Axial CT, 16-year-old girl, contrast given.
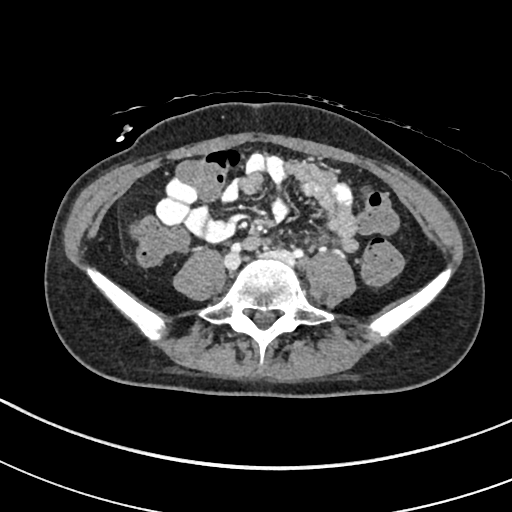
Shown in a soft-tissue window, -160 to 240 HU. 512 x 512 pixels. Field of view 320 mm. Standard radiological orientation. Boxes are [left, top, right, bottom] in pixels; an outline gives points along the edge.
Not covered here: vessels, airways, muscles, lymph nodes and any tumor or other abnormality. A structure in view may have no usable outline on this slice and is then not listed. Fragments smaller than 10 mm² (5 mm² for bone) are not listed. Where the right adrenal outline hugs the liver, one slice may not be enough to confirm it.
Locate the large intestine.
At [128, 214, 191, 267]; outline 227,148 238,149 241,152 242,160 237,167 227,172 218,197 213,201 204,202 199,198 198,191 195,187 177,177 175,167 185,160 201,159 209,152; outline 365,186 373,186 390,199 391,208 399,217 399,228 394,233 382,236 402,254 406,263 393,279 379,286 363,281 360,273 360,259 366,245 373,237 381,235 376,232 361,235 357,232 357,214 364,208 365,204 365,196 361,189.
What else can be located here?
- Small intestine: outline 174,176 196,190 196,199 189,206 191,209 205,205 211,217 215,220 226,220 236,213 245,213 249,217 239,219 235,227 235,233 217,243 210,243 201,239 182,223 164,224 156,215 155,207 166,196 166,184; outline 254,152 268,153 284,160 304,160 332,171 339,182 345,182 352,195 353,214 356,218 354,238 359,248 352,253 344,250 338,238 327,228 325,213 320,204 312,196 303,195 291,175 285,177 280,184 282,199 290,212 278,224 274,222 270,203 278,194 274,181 265,170 261,172 264,178 261,191 247,195 239,189 235,200 223,203 221,195 233,178 245,174 246,162; [242, 236, 271, 250]
- Bones: outline 88,270 99,273 139,304 155,314 163,323 156,331 159,336 156,339 152,339 146,335 139,325 118,307 92,279 88,273; outline 260,259 277,260 288,266 306,301 312,307 333,316 319,324 301,322 291,331 279,333 266,345 261,361 259,345 249,334 236,331 228,322 215,323 200,315 206,308 218,304 240,273 with a hole 245,307 277,308 285,313 268,329 260,330 242,313; outline 447,270 450,271 444,285 425,305 398,326 385,335 381,335 378,331 374,330 370,326 378,318 414,296
- Skin surface: outline 228,100 299,100 338,110 354,118 404,156 453,201 477,247 485,300 475,339 452,369 434,381 394,393 338,397 208,395 139,387 107,379 83,365 64,346 50,319 44,295 44,266 50,232 64,196 87,170 129,148 157,123 207,104